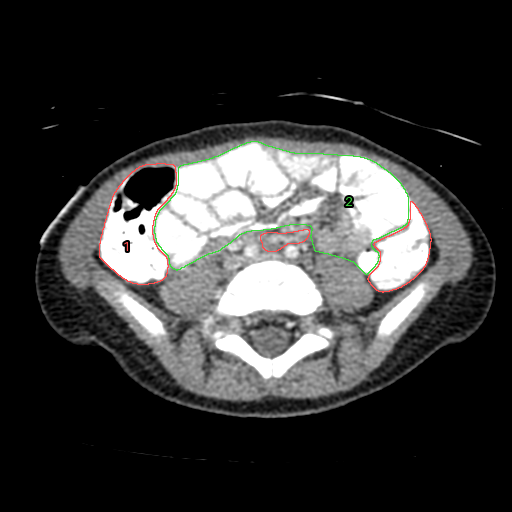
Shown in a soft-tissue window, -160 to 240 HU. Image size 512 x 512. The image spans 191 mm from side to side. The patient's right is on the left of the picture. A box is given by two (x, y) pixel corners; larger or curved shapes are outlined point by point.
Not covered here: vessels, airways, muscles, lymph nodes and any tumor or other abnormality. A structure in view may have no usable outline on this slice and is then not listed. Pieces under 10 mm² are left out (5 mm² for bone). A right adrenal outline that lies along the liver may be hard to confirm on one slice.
Pediatric CT, axial slice, 2 y, boy, IV and oral contrast given.
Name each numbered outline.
1: large bowel
2: small bowel
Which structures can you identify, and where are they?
Large bowel: outline (156, 163) (173, 164) (176, 172) (175, 188) (157, 210) (152, 226) (154, 241) (166, 256) (168, 267) (162, 280) (137, 284) (122, 278) (99, 257) (99, 243) (108, 208) (118, 186) (139, 166); outline (303, 229) (308, 229) (309, 234) (307, 238) (302, 242) (288, 243) (276, 251) (267, 251) (262, 247) (260, 235) (263, 233) (285, 233); outline (410, 201) (418, 208) (430, 233) (431, 241) (426, 264) (413, 279) (401, 287) (389, 291) (378, 291) (367, 279) (380, 260) (380, 252) (373, 244) (408, 224)
Small bowel: outline (250, 141) (295, 153) (364, 157) (379, 164) (401, 183) (408, 196) (407, 223) (372, 241) (371, 245) (379, 257) (367, 274) (352, 261) (315, 251) (310, 237) (312, 229) (305, 224) (247, 231) (220, 250) (180, 269) (170, 266) (168, 256) (156, 242) (154, 226) (159, 210) (176, 191) (178, 167) (217, 156)
Bone: (119, 294)-(164, 335); outline (321, 328) (326, 328) (331, 332) (331, 336) (325, 338) (328, 342) (325, 347) (306, 354) (292, 364) (280, 376) (276, 377) (271, 375) (267, 378) (238, 355) (217, 347) (215, 344) (216, 338) (214, 336) (217, 332) (222, 333) (221, 338) (227, 334) (235, 334) (258, 355) (272, 360) (282, 355) (305, 334) (311, 333) (318, 336); outline (263, 262) (280, 262) (286, 267) (293, 266) (300, 270) (319, 292) (320, 304) (307, 314) (298, 314) (287, 309) (259, 309) (244, 315) (219, 312) (217, 307) (220, 298) (230, 282) (246, 268); outline (420, 284) (423, 284) (424, 293) (416, 305) (391, 332) (388, 334) (379, 333) (381, 322) (386, 315)
Body surface (skin): outline (265, 119) (345, 128) (414, 162) (444, 184) (469, 210) (485, 234) (494, 261) (493, 298) (487, 315) (472, 334) (376, 393) (338, 409) (307, 416) (233, 417) (197, 411) (160, 399) (136, 384) (101, 353) (70, 341) (55, 331) (42, 312) (36, 291) (36, 260) (44, 232) (70, 196) (87, 180) (157, 140) (211, 124)